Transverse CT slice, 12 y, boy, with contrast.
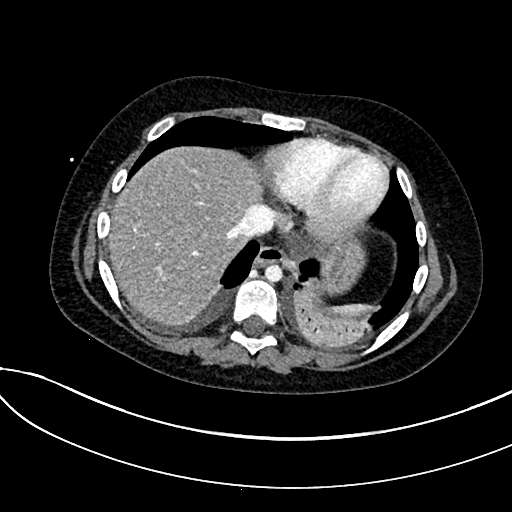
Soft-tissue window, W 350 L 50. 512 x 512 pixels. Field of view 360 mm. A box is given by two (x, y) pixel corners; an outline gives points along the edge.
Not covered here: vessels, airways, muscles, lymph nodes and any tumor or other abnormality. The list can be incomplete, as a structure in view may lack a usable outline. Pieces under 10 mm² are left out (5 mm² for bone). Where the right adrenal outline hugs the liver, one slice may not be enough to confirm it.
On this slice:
[{"structure": "liver", "location": ["outline (179, 146) (241, 152) (257, 168) (263, 183) (263, 196) (249, 205) (232, 228) (235, 235) (247, 236) (248, 239) (219, 276) (220, 287) (213, 298) (191, 321) (167, 325) (140, 313) (125, 298) (112, 265) (110, 230) (114, 205) (129, 181) (153, 157)"]},
{"structure": "right lung", "location": ["outline (202, 116) (267, 126) (282, 130) (287, 136) (286, 139) (275, 143) (252, 142) (230, 147) (174, 145) (156, 153) (139, 168) (132, 171) (136, 161) (151, 142) (177, 124) (190, 118)", "outline (252, 241) (256, 242) (259, 248) (251, 261) (249, 272) (236, 285) (232, 287) (225, 286) (221, 280) (227, 268) (245, 247)"]},
{"structure": "spinal canal", "location": ["(243, 316)-(264, 336)"]},
{"structure": "esophagus", "location": ["(254, 247)-(284, 267)"]},
{"structure": "heart", "location": ["outline (296, 138) (319, 138) (355, 146) (384, 163) (388, 170) (387, 187) (368, 223) (333, 239) (316, 238) (307, 230) (306, 212) (268, 188) (263, 172) (265, 154)"]},
{"structure": "left lung", "location": ["(301, 261)-(318, 277)", "outline (392, 173) (413, 215) (418, 264) (406, 301) (391, 319) (376, 327) (370, 320) (381, 307) (382, 296) (391, 282) (397, 264) (394, 240) (374, 224) (374, 216) (388, 191)"]},
{"structure": "stomach", "location": ["(324, 234)-(367, 295)"]},
{"structure": "spleen", "location": ["(328, 303)-(380, 315)"]},
{"structure": "bones", "location": ["(97, 212)-(109, 237)", "outline (100, 261) (104, 262) (111, 272) (117, 288) (117, 299) (119, 305) (112, 298) (102, 279) (99, 270)", "(112, 170)-(126, 191)", "outline (170, 118) (172, 124) (167, 129) (157, 137) (153, 139) (148, 139) (148, 134) (155, 125)", "outline (236, 331) (246, 338) (257, 340) (264, 338) (266, 336) (271, 336) (275, 339) (276, 343) (274, 345) (265, 345) (259, 348) (254, 353) (251, 353) (244, 345) (231, 338) (231, 335)", "(234, 280)-(276, 323)", "(263, 114)-(305, 129)", "outline (406, 312) (408, 315) (404, 324) (381, 345) (367, 352) (367, 350) (376, 342) (378, 336) (391, 323)", "outline (398, 169) (403, 171) (411, 187) (411, 196) (409, 197) (404, 192) (398, 179)", "(413, 265)-(427, 292)", "(416, 222)-(426, 245)"]},
{"structure": "skin surface", "location": ["outline (190, 76) (215, 76) (274, 90) (374, 100) (411, 118) (436, 142) (467, 194) (477, 222) (483, 257) (481, 291) (475, 309) (458, 336) (437, 358) (404, 379) (368, 389) (309, 394) (233, 391) (181, 381) (146, 367) (87, 334) (64, 315) (50, 284) (50, 250) (60, 205) (78, 161) (109, 121) (130, 102) (160, 84)"]}]